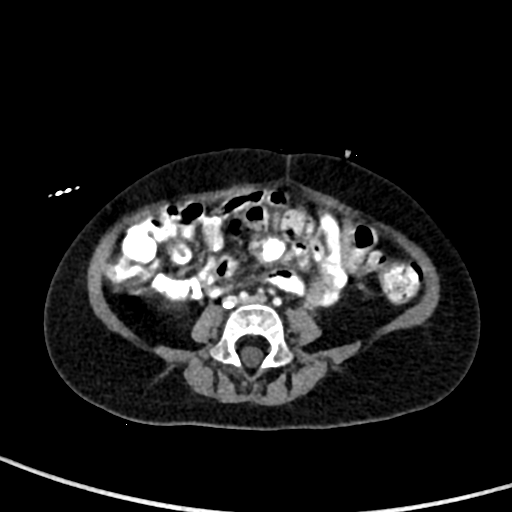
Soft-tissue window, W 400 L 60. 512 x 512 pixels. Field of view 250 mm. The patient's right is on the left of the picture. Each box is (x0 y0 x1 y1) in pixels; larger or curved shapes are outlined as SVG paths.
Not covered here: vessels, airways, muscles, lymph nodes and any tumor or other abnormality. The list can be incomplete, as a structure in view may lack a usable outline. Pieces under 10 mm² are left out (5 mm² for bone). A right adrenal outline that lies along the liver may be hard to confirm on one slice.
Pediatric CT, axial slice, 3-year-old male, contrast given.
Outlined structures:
Small bowel: outline M262 188H274L297 200L338 211L376 231L378 242L365 256V275L351 277L333 305L315 307L271 283L230 291L215 300H174L140 279L142 271L156 259L158 246L179 236L180 213L186 203L215 202L233 194Z with a hole M253 203H264L270 209H306L316 223L313 238L286 244L278 235L253 233L239 238L227 235L223 228L228 216Z. Large bowel at outline M168 203L181 206L177 222L178 234L174 238L157 244L155 257L138 275L139 280L150 286L153 291L138 295L114 294L104 273V265L120 254L127 228L131 224Z; (226 205 314 243); (366 250 424 305). Bone at outline M251 304L266 306L277 315L281 323L285 347L291 356L287 362L276 366H261L271 351V344L265 336L259 333H245L234 342L233 348L240 362L238 366L224 362L212 355V351L224 334L226 324L231 315L242 306Z. The body surface (skin) is at outline M239 146L343 154L398 183L431 212L469 272L480 317L479 340L473 360L461 381L445 397L424 409L366 424L328 429L241 430L130 421L85 400L62 379L46 346L44 307L54 272L78 232L112 197L152 169L189 154Z.